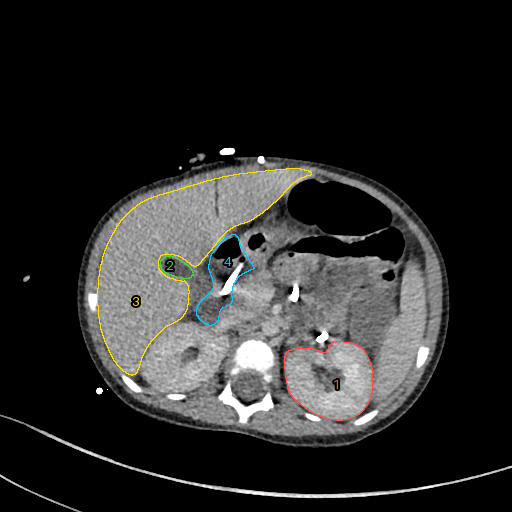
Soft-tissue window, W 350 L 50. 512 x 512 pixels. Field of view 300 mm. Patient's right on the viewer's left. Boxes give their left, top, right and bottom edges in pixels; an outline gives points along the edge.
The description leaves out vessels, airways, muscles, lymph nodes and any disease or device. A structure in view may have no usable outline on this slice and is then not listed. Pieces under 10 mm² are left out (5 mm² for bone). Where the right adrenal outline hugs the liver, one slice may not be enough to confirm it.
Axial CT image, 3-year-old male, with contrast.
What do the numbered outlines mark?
1: left kidney
2: gallbladder
3: liver
4: duodenum
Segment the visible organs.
The spinal canal is at outline (247, 370) (258, 373) (262, 377) (264, 383) (262, 394) (259, 397) (252, 400) (244, 400) (240, 398) (233, 389) (233, 381) (235, 377) (239, 373). Liver at outline (286, 168) (300, 168) (311, 174) (294, 182) (262, 213) (228, 230) (198, 265) (193, 266) (173, 254) (160, 256) (159, 269) (166, 276) (187, 283) (187, 309) (180, 319) (166, 326) (150, 342) (135, 374) (123, 371) (113, 360) (104, 341) (97, 305) (102, 256) (120, 220) (137, 204) (159, 194) (222, 176); 60.0 cm². Gallbladder: outline (165, 256) (175, 257) (187, 264) (193, 272) (191, 277) (181, 278) (164, 272) (160, 267) (160, 260); 1.9 cm². Spleen: outline (410, 264) (414, 264) (419, 269) (423, 280) (425, 295) (423, 334) (403, 380) (386, 397) (377, 400) (374, 397) (374, 389) (378, 356) (390, 326) (400, 313) (402, 277); 13.0 cm². The stomach is at outline (270, 219) (277, 220) (284, 226) (286, 230) (285, 235) (276, 245) (267, 252) (259, 257) (252, 258) (249, 256) (242, 244) (240, 235) (247, 228); 4.2 cm². Pancreas at outline (257, 270) (268, 270) (275, 285) (275, 296) (273, 301) (267, 308) (260, 310) (251, 309) (240, 304) (234, 295) (234, 288) (237, 282) (244, 275); 4.6 cm². The duodenum is at outline (231, 234) (235, 234) (238, 237) (241, 247) (254, 268) (237, 278) (232, 287) (231, 303) (220, 310) (218, 320) (214, 324) (208, 325) (198, 318) (196, 308) (213, 287) (208, 269) (210, 255) (215, 247); 8.7 cm². The small intestine is at outline (393, 224) (401, 229) (407, 243) (397, 281) (397, 295) (384, 285) (363, 285) (351, 296) (344, 340) (332, 340) (321, 347) (300, 340) (294, 332) (272, 270) (272, 261) (279, 249) (302, 234) (357, 238) (380, 232); 34.8 cm². Large intestine: outline (201, 266) (206, 269) (209, 275) (210, 288) (198, 299) (194, 306) (194, 310) (190, 311) (189, 306) (191, 282) (196, 270); outline (309, 177) (339, 180) (364, 189) (392, 210) (392, 223) (384, 229) (362, 236) (332, 235) (296, 223) (286, 213) (285, 197) (293, 185); outline (365, 286) (388, 288) (393, 294) (396, 303) (395, 313) (375, 353) (372, 353) (361, 344) (352, 340) (349, 336) (349, 314) (352, 297) (359, 289); 26.8 cm². Right kidney at outline (179, 322) (195, 322) (219, 334) (226, 334) (228, 349) (214, 373) (201, 385) (182, 392) (162, 392) (145, 379) (141, 369) (144, 358) (155, 340) (167, 328); 15.6 cm². Left kidney: outline (336, 341) (350, 342) (361, 347) (372, 368) (372, 393) (367, 405) (359, 414) (342, 420) (317, 415) (297, 402) (288, 390) (284, 369) (284, 356) (288, 350) (313, 348) (325, 352); 19.3 cm². Bones at left=88, top=294, right=96, bottom=308; left=124, top=377, right=139, bottom=391; left=170, top=394, right=181, bottom=399; outline (228, 386) (232, 396) (244, 407) (260, 402) (267, 395) (271, 399) (272, 406) (266, 410) (255, 411) (244, 421) (242, 421) (236, 409) (220, 399) (220, 395); outline (249, 340) (262, 342) (271, 351) (272, 362) (266, 369) (259, 370) (254, 367) (242, 367) (237, 363) (236, 356) (238, 349) (241, 345); left=307, top=414, right=317, bottom=420; left=356, top=412, right=375, bottom=424; left=417, top=347, right=427, bottom=365. Skin surface: outline (242, 155) (318, 162) (378, 182) (417, 214) (433, 236) (443, 258) (449, 289) (449, 315) (435, 369) (420, 395) (402, 415) (385, 428) (351, 445) (290, 447) (241, 433) (191, 429) (148, 417) (129, 407) (104, 384) (86, 347) (78, 318) (78, 274) (88, 239) (105, 212) (119, 199) (149, 182) (200, 164) (228, 161).